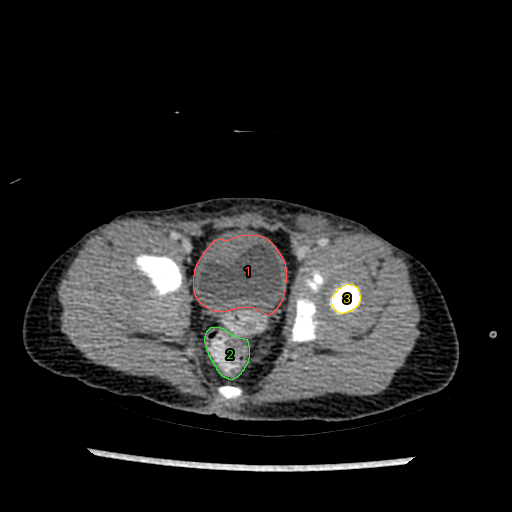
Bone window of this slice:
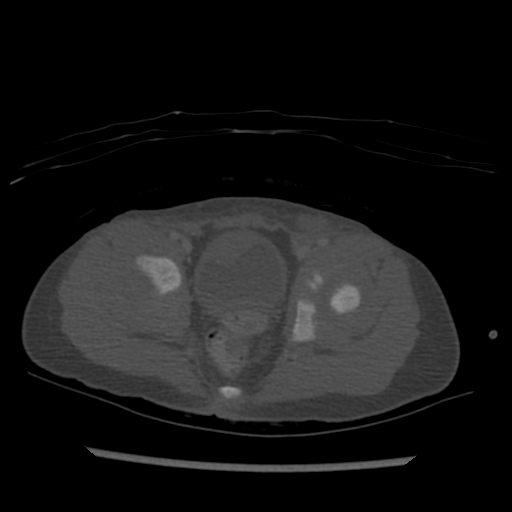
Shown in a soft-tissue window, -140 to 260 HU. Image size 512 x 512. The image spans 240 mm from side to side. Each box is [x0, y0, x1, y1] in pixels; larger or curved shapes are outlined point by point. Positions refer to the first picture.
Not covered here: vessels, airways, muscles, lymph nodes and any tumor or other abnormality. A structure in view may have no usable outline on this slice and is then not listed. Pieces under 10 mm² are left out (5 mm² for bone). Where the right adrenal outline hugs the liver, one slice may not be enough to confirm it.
Transverse CT slice, 2-year-old male, IV and oral contrast given.
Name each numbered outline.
1: urinary bladder
2: rectum
3: left femoral head
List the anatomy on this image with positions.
- Urinary bladder: outline 241,235 267,238 284,260 286,282 283,298 269,315 252,307 214,311 200,303 194,294 194,269 204,251 214,240 228,240
- Rectum: [204, 327, 249, 379]
- Left femoral head: [331, 284, 360, 313]
- Other bones: [137, 256, 181, 293]; [219, 386, 240, 398]; [292, 300, 315, 340]; [310, 275, 322, 288]
- Skin surface: outline 226,197 284,200 336,214 365,226 418,260 438,285 455,327 458,360 449,382 427,397 352,421 239,422 185,413 142,399 102,391 54,374 35,362 24,344 24,315 41,277 64,251 91,230 122,214